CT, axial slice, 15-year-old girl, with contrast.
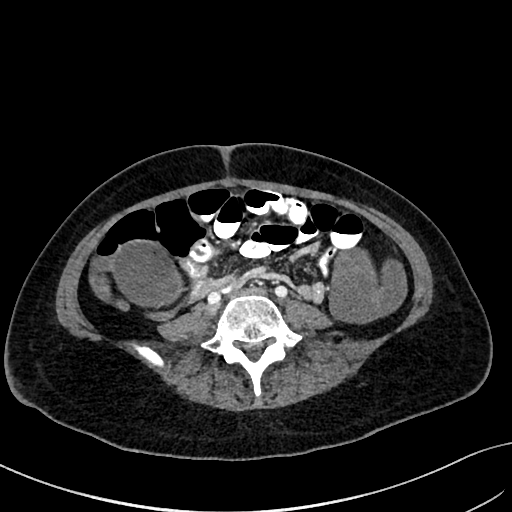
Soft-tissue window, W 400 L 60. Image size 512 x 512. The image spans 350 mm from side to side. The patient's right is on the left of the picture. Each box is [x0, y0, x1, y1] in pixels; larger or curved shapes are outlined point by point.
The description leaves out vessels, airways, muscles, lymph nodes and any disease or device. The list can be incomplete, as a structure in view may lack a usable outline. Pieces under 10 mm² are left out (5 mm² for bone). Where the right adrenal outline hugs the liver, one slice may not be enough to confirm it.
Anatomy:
Small intestine: outline 202,239 209,241 216,249 214,256 207,264 209,266 208,274 211,277 218,278 227,274 239,276 257,265 265,265 270,273 285,274 298,286 322,280 324,283 322,301 319,304 308,301 279,279 251,277 243,285 227,293 213,289 201,299 191,302 187,294 189,277 179,265 178,260 186,259 194,245; outline 208,187 223,187 235,193 255,187 299,198 307,204 328,202 345,212 359,215 364,223 363,234 355,245 335,252 329,262 326,279 318,263 331,242 326,233 264,257 245,257 239,248 258,225 288,223 290,219 269,209 261,216 243,222 233,236 223,239 214,233 210,222 201,221 192,212 187,202 190,193; outline 320,239 321,243 316,254 313,257 308,253 305,253 292,263 288,260 288,256 294,251; 52.0 cm²
Large intestine: outline 181,196 192,215 207,229 207,235 196,241 182,259 167,253 184,282 180,295 157,309 136,305 119,290 110,270 112,291 129,306 123,310 103,300 89,279 92,257 101,238 125,214; outline 186,299 189,300 188,302 171,318 167,320 148,319 143,315 145,312 162,312 171,310; outline 355,247 367,250 378,271 387,257 401,261 407,279 406,297 395,311 359,324 335,319 330,312 328,300 336,254 340,250; 64.8 cm²
Bones: outline 138,347 145,347 150,349 157,354 162,363 159,365 152,362 139,352 137,349; outline 252,295 262,296 271,301 287,327 301,336 292,346 284,344 283,358 271,362 263,370 259,379 259,395 254,391 251,376 238,361 228,363 221,353 202,346 215,335 218,322 227,305 235,298 with a hole 270,336 274,336 276,341 266,348 256,362 250,361 232,345 235,339 258,342
Skin surface: outline 248,142 299,148 347,164 402,195 432,221 454,251 487,318 492,356 489,371 480,387 459,401 357,441 300,455 267,456 247,461 182,459 126,451 66,427 21,402 4,375 2,348 24,281 68,215 98,186 144,158 184,146